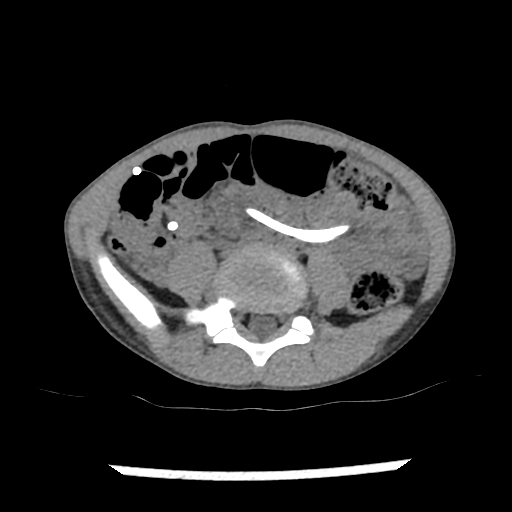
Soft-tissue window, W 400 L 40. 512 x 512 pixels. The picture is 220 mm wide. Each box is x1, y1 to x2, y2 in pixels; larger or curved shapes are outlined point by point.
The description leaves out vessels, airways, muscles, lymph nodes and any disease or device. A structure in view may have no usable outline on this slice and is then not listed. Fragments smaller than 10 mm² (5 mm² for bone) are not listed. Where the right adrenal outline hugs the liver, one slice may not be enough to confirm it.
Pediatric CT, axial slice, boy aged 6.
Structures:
Small intestine: outline [236, 133, 251, 135, 249, 160, 257, 180, 265, 187, 301, 199, 335, 196, 368, 225, 398, 223, 412, 211, 416, 212, 429, 237, 429, 260, 425, 269, 410, 279, 395, 266, 377, 261, 350, 272, 331, 247, 300, 251, 225, 235, 213, 228, 175, 249, 172, 234, 163, 221, 164, 180, 148, 169, 134, 173, 134, 166, 155, 154]; 33.6 cm². The large intestine is at outline [142, 171, 156, 174, 163, 184, 161, 217, 171, 242, 164, 286, 140, 276, 105, 242, 114, 199, 120, 185, 128, 176, 136, 176]; outline [261, 134, 334, 145, 356, 153, 401, 184, 409, 197, 407, 215, 397, 221, 369, 223, 338, 195, 300, 197, 265, 185, 259, 180, 250, 156, 251, 142]; outline [378, 264, 393, 268, 401, 275, 404, 283, 402, 297, 396, 303, 374, 312, 362, 315, 352, 313, 345, 302, 346, 292, 352, 277, 360, 270]; 29.1 cm². The bones are at outline [101, 257, 106, 257, 116, 270, 151, 303, 159, 319, 159, 323, 152, 327, 148, 327, 128, 309, 106, 281, 98, 261]; outline [220, 298, 233, 302, 234, 305, 229, 309, 232, 326, 241, 337, 249, 342, 264, 344, 283, 336, 292, 327, 294, 318, 298, 316, 306, 318, 310, 322, 313, 331, 308, 336, 309, 340, 307, 342, 283, 346, 274, 351, 263, 365, 256, 365, 245, 350, 231, 343, 215, 342, 213, 337, 208, 334, 206, 325, 202, 321, 191, 321, 188, 318, 188, 314, 193, 310, 202, 311, 216, 304]. The skin surface is at outline [280, 122, 305, 122, 353, 136, 394, 156, 418, 174, 437, 195, 451, 223, 455, 255, 449, 281, 429, 318, 400, 349, 378, 365, 340, 383, 303, 391, 220, 389, 191, 383, 125, 347, 92, 314, 78, 290, 68, 259, 64, 237, 68, 210, 74, 199, 95, 178, 171, 132, 196, 124, 259, 126].